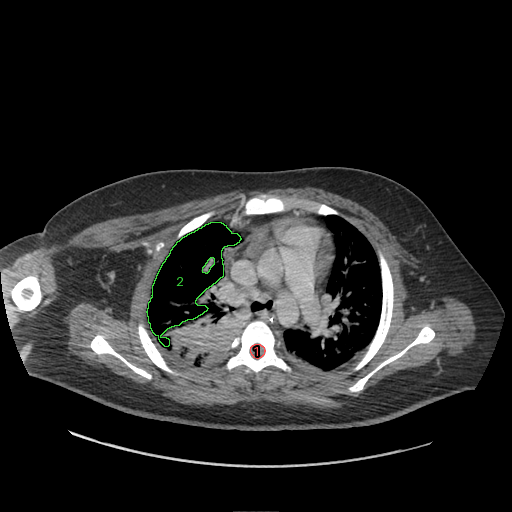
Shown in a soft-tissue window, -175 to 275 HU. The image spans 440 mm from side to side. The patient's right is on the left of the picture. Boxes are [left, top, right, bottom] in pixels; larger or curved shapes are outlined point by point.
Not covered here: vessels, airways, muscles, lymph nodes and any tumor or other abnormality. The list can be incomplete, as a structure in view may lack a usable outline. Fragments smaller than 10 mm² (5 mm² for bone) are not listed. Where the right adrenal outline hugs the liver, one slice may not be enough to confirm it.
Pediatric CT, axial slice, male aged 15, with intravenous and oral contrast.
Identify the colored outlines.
1: vertebral canal
2: right lung
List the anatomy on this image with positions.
- Right lung: outline 210,222 223,223 241,239 222,249 223,276 195,301 198,305 205,305 207,310 193,319 168,328 160,336 169,339 169,345 164,346 152,332 146,312 152,296 152,285 176,242 with a hole 211,257 214,263 206,273 203,272 202,268; area 41.9 cm²
- Vertebral canal: [250, 344, 265, 358]
- Esophagus: [261, 312, 276, 324]; area 1.1 cm²
- Left lung: outline 331,215 339,216 355,227 375,252 381,279 381,310 370,341 343,363 325,370 290,351 286,347 284,333 290,329 301,330 311,338 320,338 322,342 328,338 336,340 342,324 348,322 348,310 339,308 341,294 332,295 326,290 336,256 333,235 326,225 326,218; [331, 312, 341, 323]; area 50.8 cm²
- Bone: [11, 275, 41, 310]; outline 97,335 102,336 111,348 127,362 137,368 142,369 151,377 147,378 135,372 122,360 113,354 96,353 91,348 90,344; outline 140,326 144,329 151,342 159,352 165,365 170,371 167,371 159,367 150,359 139,337 138,328; outline 205,214 209,214 209,216 199,226 179,235 181,229 185,225 195,218; outline 258,321 263,322 269,328 274,340 274,353 283,361 288,369 283,369 275,365 267,365 260,370 255,371 245,364 228,368 227,364 230,359 236,356 241,349 241,338 245,329 249,324 with a hole 256,342 260,343 265,348 264,355 258,360 255,360 249,354 250,346; [232, 338, 239, 347]; [246, 198, 283, 213]; [318, 204, 336, 214]; outline 426,326 430,328 434,333 434,336 430,341 427,343 419,343 411,346 398,358 382,366 367,379 360,390 352,391 350,389 359,380 372,372 381,363 405,349; outline 381,257 383,258 388,267 393,286 393,305 390,326 379,349 365,364 360,368 356,369 356,367 367,353 380,324 383,303
- Body surface (skin): outline 320,166 372,172 410,190 427,206 489,286 503,316 493,350 471,389 396,419 365,427 241,431 131,415 35,377 28,371 16,345 1,293 1,246 39,231 59,210 77,198 132,176 182,169 274,172